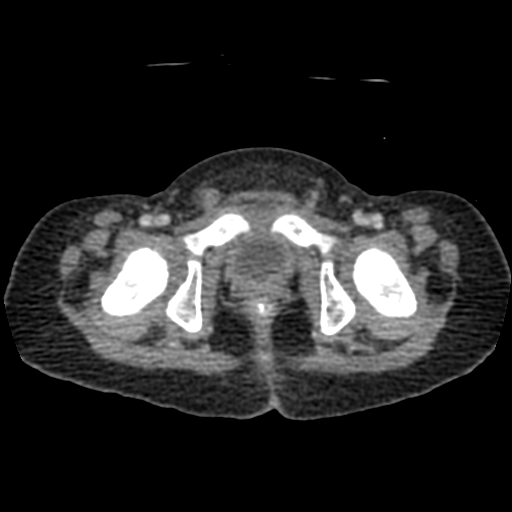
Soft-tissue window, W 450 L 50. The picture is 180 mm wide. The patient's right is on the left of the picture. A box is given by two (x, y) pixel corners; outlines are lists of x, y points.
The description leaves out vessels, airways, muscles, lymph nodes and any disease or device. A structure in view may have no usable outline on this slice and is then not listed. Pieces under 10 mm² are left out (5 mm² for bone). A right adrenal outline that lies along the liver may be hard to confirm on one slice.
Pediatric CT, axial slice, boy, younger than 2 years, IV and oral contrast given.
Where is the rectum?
Outline (260, 295) (276, 299) (278, 301) (278, 306) (273, 317) (267, 324) (263, 326) (256, 326) (246, 318) (242, 312) (240, 304) (244, 300); area 1.1 cm².
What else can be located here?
Upper right femur: outline (142, 247) (150, 247) (164, 257) (168, 267) (168, 278) (164, 291) (154, 301) (135, 313) (123, 316) (113, 316) (106, 313) (100, 304) (102, 294) (121, 271) (127, 256); area 3.9 cm²
Bladder: outline (248, 233) (276, 234) (287, 241) (295, 257) (295, 266) (285, 280) (269, 286) (249, 286) (238, 283) (230, 277) (227, 271) (230, 250) (240, 237); area 3.8 cm²
Upper left femur: outline (369, 247) (382, 249) (394, 259) (417, 301) (417, 309) (412, 315) (408, 317) (384, 315) (378, 312) (356, 288) (352, 279) (354, 262) (357, 256); area 3.9 cm²
Remaining bones: outline (189, 260) (199, 262) (201, 273) (200, 311) (202, 321) (201, 327) (196, 332) (187, 331) (171, 319) (166, 313) (168, 302) (175, 295) (188, 276) (187, 263); outline (225, 214) (237, 214) (241, 216) (247, 222) (248, 229) (246, 231) (237, 233) (232, 238) (220, 245) (207, 245) (203, 249) (201, 254) (195, 254) (187, 247) (184, 238) (203, 230); outline (287, 214) (298, 216) (318, 233) (331, 238) (332, 242) (328, 250) (324, 253) (321, 248) (315, 243) (312, 243) (307, 246) (298, 245) (281, 232) (273, 231) (272, 227) (274, 222) (281, 216); outline (324, 262) (330, 262) (332, 264) (333, 276) (355, 306) (355, 313) (352, 318) (339, 330) (330, 335) (325, 334) (321, 330) (320, 325) (322, 303) (320, 273)
Body surface (skin): outline (250, 147) (275, 147) (306, 154) (374, 192) (440, 190) (459, 196) (474, 206) (510, 254) (507, 299) (510, 308) (486, 356) (465, 374) (420, 395) (356, 413) (318, 419) (277, 415) (220, 418) (185, 413) (58, 379) (40, 371) (24, 357) (1, 306) (0, 292) (24, 240) (45, 214) (78, 198) (152, 191) (206, 158)